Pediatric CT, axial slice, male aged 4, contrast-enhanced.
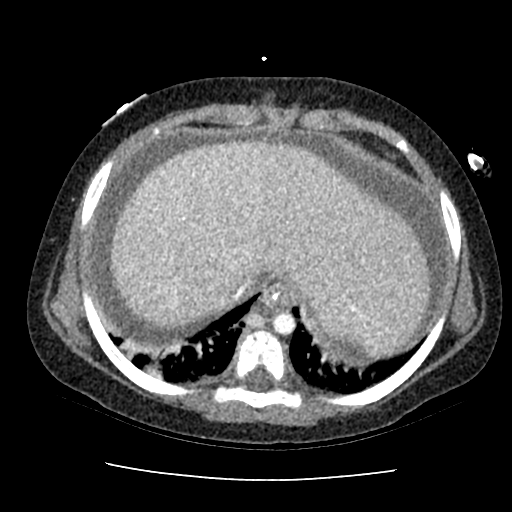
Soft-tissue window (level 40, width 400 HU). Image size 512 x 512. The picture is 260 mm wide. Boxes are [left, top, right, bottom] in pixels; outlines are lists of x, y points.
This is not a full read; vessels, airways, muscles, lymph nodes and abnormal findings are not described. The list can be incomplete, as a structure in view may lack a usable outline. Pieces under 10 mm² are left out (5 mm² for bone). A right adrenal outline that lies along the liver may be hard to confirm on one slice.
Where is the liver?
Outline 260,140 294,144 320,154 356,185 398,213 409,225 424,251 431,289 425,318 403,348 374,358 359,346 332,336 296,288 274,271 260,275 230,305 178,329 150,327 126,308 112,278 110,250 120,214 135,188 161,163 191,148 219,142; area 121.2 cm².
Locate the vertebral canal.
At [248, 370, 269, 390].
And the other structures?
- Right lung: [136, 357, 146, 364]; outline 230,331 234,334 237,332 237,337 235,339 233,352 229,360 220,369 215,363 211,364 212,360 207,357 206,354 212,354 215,350 215,340; [213, 308, 242, 331]; area 2.7 cm²
- Esophagus: [252, 282, 295, 319]; area 2.7 cm²
- Bone: outline 109,162 111,163 111,166 104,188 91,216 83,224 82,210 85,195 92,180 102,167; outline 85,294 91,300 101,324 112,343 135,367 152,377 159,377 163,382 177,386 186,391 181,394 157,393 138,385 125,375 108,357 92,330 84,305; [215, 388, 300, 407]; [237, 331, 283, 379]; outline 442,318 443,321 441,329 427,355 414,371 391,391 375,401 364,404 345,405 331,401 363,392 393,375 416,353; [397, 140, 407, 151]; outline 442,192 453,206 458,218 460,228 460,244 457,256 455,255 454,250 452,248 443,218 440,195
- Body surface (skin): outline 224,76 315,76 357,84 415,113 446,144 479,199 495,249 501,282 502,305 497,337 487,361 472,378 399,421 375,431 314,443 251,445 189,437 133,421 70,389 45,367 28,329 28,288 48,217 73,163 102,125 117,111 124,111 133,99 174,84